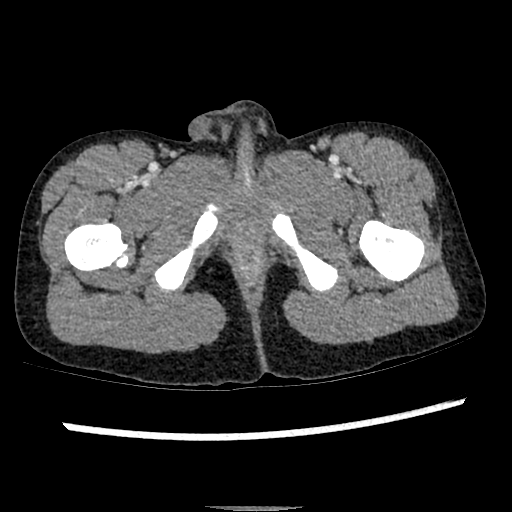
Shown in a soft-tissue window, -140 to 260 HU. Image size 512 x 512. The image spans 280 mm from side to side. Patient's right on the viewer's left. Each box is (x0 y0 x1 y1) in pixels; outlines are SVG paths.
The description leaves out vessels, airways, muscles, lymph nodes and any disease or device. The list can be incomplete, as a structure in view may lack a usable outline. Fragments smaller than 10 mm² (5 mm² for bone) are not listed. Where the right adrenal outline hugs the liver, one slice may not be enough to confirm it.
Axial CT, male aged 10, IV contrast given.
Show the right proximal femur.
Outline M104 223H112L121 228V238L128 244L126 250L127 265L118 267L112 263L106 267L91 271L77 269L68 261L64 253L63 244L66 236L71 230L81 224Z; 7.7 cm².
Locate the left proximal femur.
Outline M368 220H376L408 230L423 242V259L418 268L405 279L392 281L384 277L376 271L361 251L359 246L360 233L362 226Z; 8.7 cm².
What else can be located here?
Rectum: (240 237 256 258)
Gonad (testis): (189 116 211 140); 1.4 cm²
Other bones: outline M210 204L216 208L212 212L217 219L214 230L204 241L194 248L182 282L175 289H166L161 287L156 281L155 272L191 244L193 231L197 221L208 209Z; outline M279 213L289 217L299 245L337 271V278L331 287L325 290H319L311 285L296 254V251L282 239L272 227V222Z
Skin surface: outline M240 101L260 105L283 132L291 135L341 122L373 121L397 126L419 138L435 155L447 176L481 272L485 307L477 327L435 349L348 375L313 380L267 378L245 384L209 386L134 381L62 365L36 351L18 325L14 282L24 208L32 186L47 162L73 141L99 132L140 130L177 138L185 133L193 117Z